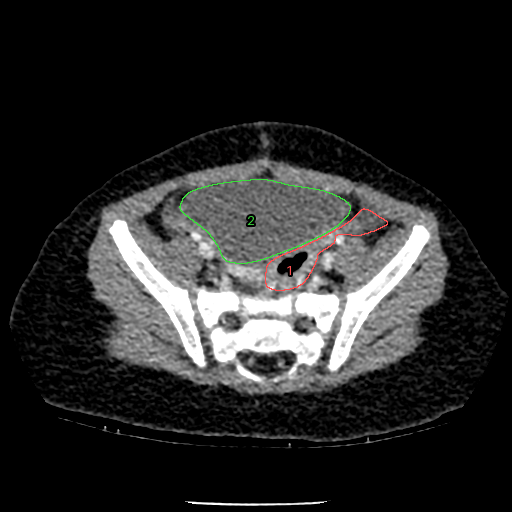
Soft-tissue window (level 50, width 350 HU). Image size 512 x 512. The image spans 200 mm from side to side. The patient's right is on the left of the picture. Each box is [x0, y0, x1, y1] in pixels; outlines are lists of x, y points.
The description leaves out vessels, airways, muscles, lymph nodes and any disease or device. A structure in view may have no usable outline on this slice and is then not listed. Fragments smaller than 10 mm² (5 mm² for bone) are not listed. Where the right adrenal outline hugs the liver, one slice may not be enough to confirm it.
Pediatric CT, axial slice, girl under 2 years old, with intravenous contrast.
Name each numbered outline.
1: large intestine
2: urinary bladder
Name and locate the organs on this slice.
Urinary bladder: outline 250,179 324,190 348,202 350,210 337,226 301,245 257,261 229,262 222,257 210,235 179,206 182,198 197,188; 14.9 cm². Uterus and cervix at [228, 264, 261, 277]. The large intestine is at outline 363,208 383,218 387,221 387,224 361,235 336,235 334,243 317,255 308,277 297,287 275,290 266,286 266,266 271,260 333,231 349,221; 4.4 cm². The bones are at outline 116,220 125,222 134,241 152,265 176,289 187,295 194,313 193,321 202,349 203,365 196,363 186,351 179,332 168,313 132,271 120,253 109,231; [196, 290, 239, 327]; outline 250,320 283,321 299,336 308,336 316,332 320,335 323,345 319,349 317,358 311,364 299,363 298,354 291,349 257,351 242,348 237,350 231,359 220,361 214,353 210,336 212,331 220,328 226,334 235,333; [238, 365, 259, 380]; [242, 296, 291, 315]; [295, 293, 338, 332]; outline 415,225 421,225 426,229 429,234 427,241 406,273 369,312 357,331 346,358 337,368 332,370 329,367 330,359 336,337 340,331 347,295 361,289 390,262 404,246. The skin surface is at outline 258,120 297,122 333,132 429,189 459,219 508,298 491,353 470,393 453,410 427,423 334,443 173,434 82,415 53,404 43,395 28,371 12,327 14,301 47,237 80,201 129,166 201,132.